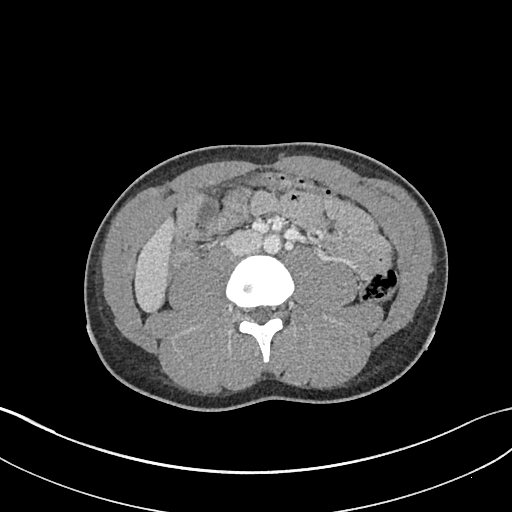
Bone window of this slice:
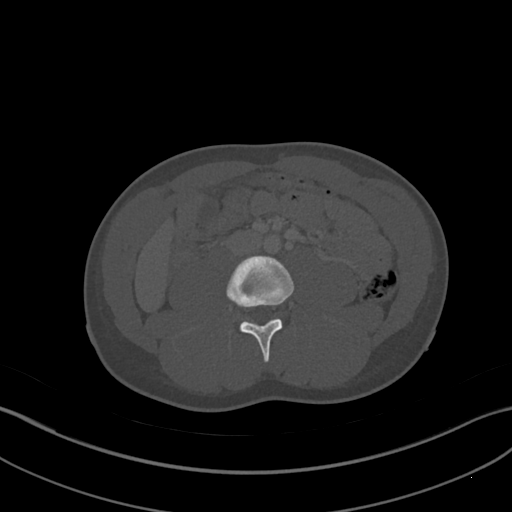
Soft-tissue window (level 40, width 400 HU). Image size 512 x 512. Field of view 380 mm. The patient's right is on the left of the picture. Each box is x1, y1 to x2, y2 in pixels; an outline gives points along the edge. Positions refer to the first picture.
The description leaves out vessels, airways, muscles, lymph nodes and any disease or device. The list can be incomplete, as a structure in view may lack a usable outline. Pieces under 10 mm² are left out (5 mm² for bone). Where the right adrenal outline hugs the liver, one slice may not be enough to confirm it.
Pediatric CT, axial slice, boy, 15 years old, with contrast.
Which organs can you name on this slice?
Liver, gallbladder, small intestine and large intestine.
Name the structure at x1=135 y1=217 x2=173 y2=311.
Liver.
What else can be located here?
- Gallbladder: x1=196 y1=196 x2=218 y2=225
- Small intestine: outline [201, 192, 203, 193, 203, 195, 197, 202, 193, 223, 176, 235, 176, 211, 178, 206]; outline [256, 190, 296, 190, 354, 203, 374, 218, 380, 233, 389, 242, 392, 251, 389, 265, 358, 281, 355, 265, 350, 259, 323, 250, 323, 237, 318, 229, 302, 229, 275, 211, 254, 215, 250, 201]
- Large intestine: outline [260, 171, 303, 176, 323, 184, 339, 196, 328, 196, 298, 188, 256, 187, 247, 202, 249, 221, 202, 242, 182, 262, 169, 280, 168, 260, 173, 240, 196, 223, 206, 228, 222, 208, 222, 201, 213, 193, 213, 189, 234, 178]; x1=358 y1=267 x2=399 y2=302
- Skeleton: outline [254, 255, 269, 256, 276, 259, 289, 273, 293, 282, 293, 291, 281, 303, 244, 307, 239, 306, 226, 295, 228, 282, 236, 266, 242, 260]; outline [275, 318, 279, 318, 281, 320, 282, 327, 281, 329, 276, 331, 271, 337, 269, 359, 266, 362, 263, 359, 262, 351, 257, 340, 251, 334, 242, 332, 239, 328, 239, 325, 243, 321, 248, 321, 262, 326, 271, 319]
- Outer skin contour: outline [291, 142, 330, 144, 373, 158, 404, 178, 431, 208, 445, 241, 447, 284, 437, 324, 425, 350, 388, 385, 361, 397, 333, 403, 268, 399, 234, 409, 198, 411, 154, 399, 122, 383, 106, 368, 90, 339, 84, 303, 88, 254, 94, 236, 112, 205, 142, 174, 178, 154, 226, 144]